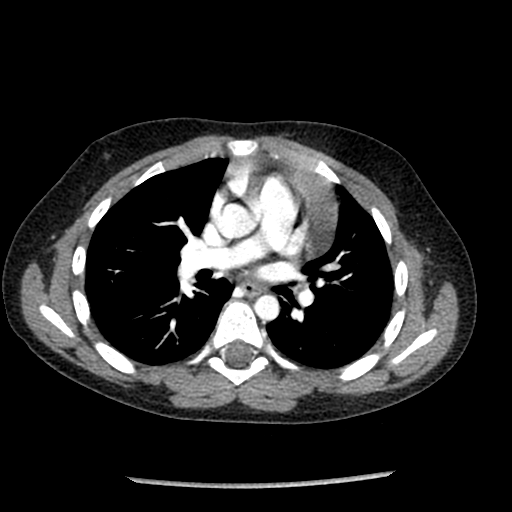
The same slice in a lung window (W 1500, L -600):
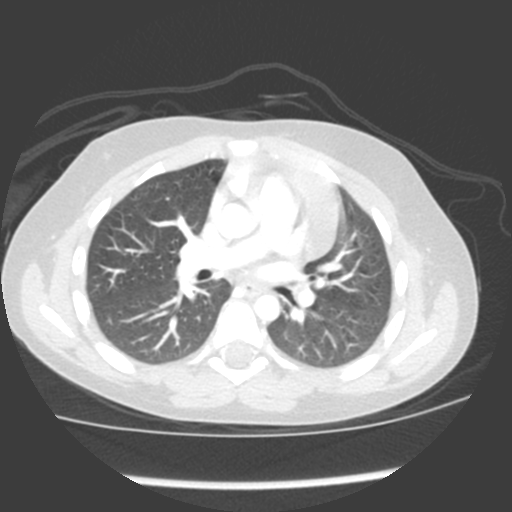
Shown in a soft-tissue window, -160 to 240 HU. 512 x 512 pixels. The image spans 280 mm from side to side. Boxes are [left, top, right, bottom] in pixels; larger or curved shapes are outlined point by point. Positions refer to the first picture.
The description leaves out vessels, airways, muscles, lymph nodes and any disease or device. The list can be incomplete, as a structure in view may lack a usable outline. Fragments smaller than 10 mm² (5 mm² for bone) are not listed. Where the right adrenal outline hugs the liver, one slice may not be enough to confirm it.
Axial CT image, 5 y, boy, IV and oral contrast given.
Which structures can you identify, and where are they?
Spinal canal at [224, 342, 252, 366]. Right lung at outline 210,158 220,158 227,164 201,230 194,233 181,215 152,222 155,226 176,226 186,240 179,250 175,269 179,285 177,293 159,307 178,306 183,297 192,300 197,294 208,296 197,285 196,277 201,270 208,270 212,280 224,278 232,287 231,293 221,306 213,328 197,349 173,361 146,363 120,350 98,326 86,292 88,248 98,223 134,188 159,174 with a hole 172,317 177,320 179,343 175,343 171,334 155,350 154,346 167,330; about 55.6 cm² on this slice. The left lung is at outline 341,189 369,216 381,236 391,271 391,301 385,324 360,355 334,367 316,367 284,352 274,343 267,328 282,313 302,324 307,308 316,298 315,288 338,286 348,292 354,291 342,284 354,274 354,267 336,279 329,279 326,275 339,270 342,257 353,251 345,245 330,261 317,267 320,273 313,279 304,272 307,263 327,253 336,240 338,225 344,218; about 32.0 cm² on this slice. Heart at outline 256,169 286,175 305,196 309,213 308,234 301,256 285,274 270,280 251,279 230,272 216,257 209,240 208,215 216,191 231,176; about 27.4 cm² on this slice. Thymus at [228, 158, 267, 173]; about 1.3 cm² on this slice. The esophagus is at [243, 280, 259, 295]. Skeleton: outline 42,305 50,308 60,317 70,329 72,333 71,336 62,331 42,313 40,309; [72, 247, 85, 273]; [73, 291, 88, 323]; [88, 199, 109, 226]; outline 99,344 104,344 121,354 131,365 133,370 131,372 121,371 106,361 97,349 97,346; outline 159,162 161,163 164,170 163,171 155,173 140,183 136,184 136,181 144,173; [194, 347, 209, 361]; outline 214,357 220,359 223,362 224,366 230,370 247,370 251,367 252,362 259,357 264,357 267,360 267,363 259,371 240,383 236,384 212,367 209,360; [214, 302, 264, 347]; [228, 141, 255, 154]; outline 268,346 280,358 292,364 293,367 284,366 278,362 269,352; [315, 161, 338, 182]; outline 369,355 374,355 377,357 377,359 375,363 367,371 353,379 345,380 341,377 346,369 352,364; [372, 208, 390, 241]; outline 398,312 403,312 402,323 394,339 389,345 386,346 385,331 394,316; outline 430,330 435,330 435,334 428,342 410,352 399,362 393,362 392,360 404,351 418,336; [395, 262, 407, 294]. Outer skin contour at outline 175,117 238,122 322,122 361,132 397,151 411,165 457,232 473,270 475,322 467,346 456,363 419,393 372,413 325,423 268,425 192,421 153,414 92,391 42,361 16,334 1,299 1,263 16,231 36,203 94,141 132,124.